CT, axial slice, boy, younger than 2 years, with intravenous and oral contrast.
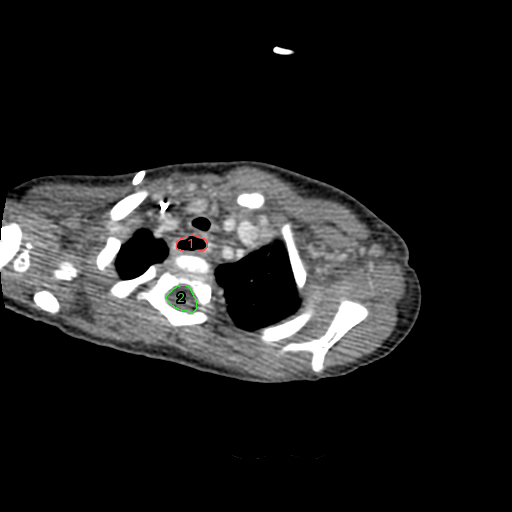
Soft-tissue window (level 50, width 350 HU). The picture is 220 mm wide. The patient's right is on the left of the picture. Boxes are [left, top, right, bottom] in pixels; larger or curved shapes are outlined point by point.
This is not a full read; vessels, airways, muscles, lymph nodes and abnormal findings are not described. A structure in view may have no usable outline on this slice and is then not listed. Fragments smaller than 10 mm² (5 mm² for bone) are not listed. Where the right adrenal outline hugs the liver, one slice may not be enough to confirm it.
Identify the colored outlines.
1: esophagus
2: spinal canal
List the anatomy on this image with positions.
| Label | Position |
|---|---|
| Right lung | [115, 229, 167, 279] |
| Spinal canal | [166, 285, 196, 312] |
| Esophagus | [176, 234, 207, 251] |
| Left lung | outline 276,242 283,246 287,254 299,305 293,312 273,323 255,329 239,327 228,311 224,289 216,279 216,269 222,264 235,263 |
| Skeleton | [0, 224, 21, 266]; [14, 250, 29, 271]; [34, 291, 58, 312]; [55, 263, 75, 279]; [96, 237, 120, 269]; [111, 192, 146, 220]; outline 152,266 155,269 154,276 150,279 139,283 125,296 118,297 112,293 111,290 117,283 138,278; outline 165,273 168,273 178,279 184,278 189,281 199,280 203,284 209,286 210,298 205,304 200,302 193,287 185,282 179,282 172,286 163,297 165,302 170,307 180,312 187,314 201,312 206,317 203,321 194,324 174,325 146,298 141,296 142,293 149,292; [176, 256, 207, 272]; [238, 193, 263, 208]; outline 307,313 309,314 307,320 292,334 274,341 267,341 263,338 264,332 268,328 281,325; outline 286,225 289,227 294,247 305,272 305,281 301,286 296,281 292,264 290,261 287,243 282,232 283,227; outline 343,301 350,301 359,304 366,310 367,314 362,320 352,326 327,349 323,356 322,366 320,369 315,370 312,366 312,351 305,349 284,349 289,344 301,344 317,340 322,337 331,325 |
| Outer skin contour | outline 204,162 259,162 277,166 344,192 384,222 404,242 409,265 419,284 419,308 407,334 387,354 340,375 318,379 250,381 100,345 16,312 6,304 0,276 0,228 8,192 12,188 32,179 53,176 118,176 163,166 |